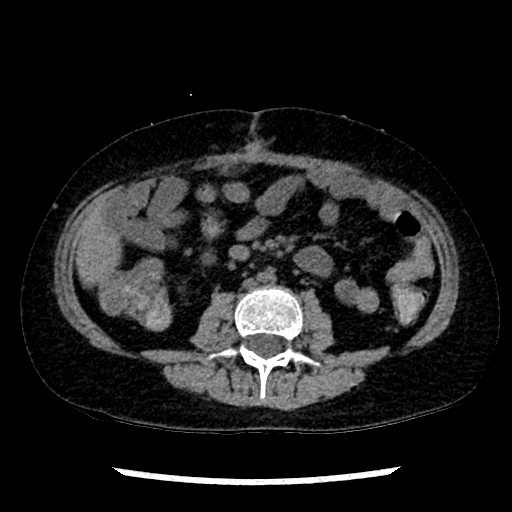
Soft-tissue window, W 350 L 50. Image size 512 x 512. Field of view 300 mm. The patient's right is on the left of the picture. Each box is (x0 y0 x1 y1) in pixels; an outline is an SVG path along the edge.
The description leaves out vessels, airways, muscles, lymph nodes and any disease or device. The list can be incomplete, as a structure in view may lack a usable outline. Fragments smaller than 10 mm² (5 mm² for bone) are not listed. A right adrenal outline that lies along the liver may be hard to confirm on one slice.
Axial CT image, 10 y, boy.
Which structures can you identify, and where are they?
| Organ or tissue | Where |
|---|---|
| Liver | outline M94 211L97 212L100 232L105 237L116 241L120 245L121 257L113 268L91 287L87 288L82 283L77 271L76 250L81 231Z |
| Small intestine | outline M162 177L182 178L189 183L185 194L176 205L177 208H185L189 212V219L182 225L163 230L167 235L175 237V248L152 251L103 233L98 209L105 200L136 182Z; outline M317 168L360 176L404 196L429 237L432 276L387 283L388 269L396 261L407 258L415 243L405 239L394 225L382 221L379 212L372 210L362 197L338 199L337 222L334 225L323 224L317 211L330 198V193L325 187L319 188L308 180L301 191L290 196L278 214L262 216L269 223L258 236L247 240L235 238L234 234L244 223L261 214L256 207V197L284 176Z; (294 245 333 277); (334 280 379 312) |
| Large intestine | outline M148 256L161 259L165 266L164 279L172 309V321L162 332L145 329L130 317L109 315L101 309L96 297V286L105 275L115 269L128 271L137 259Z; (176 280 190 301); (194 180 250 203); (199 246 217 267); (200 206 228 241); (390 282 429 327) |
| Bones | (207 348 236 360); outline M270 289L286 292L299 303L302 324L298 333L290 339L283 335L265 331L242 335L238 330L236 309L240 302L254 291Z; outline M241 347L253 352L265 360L276 356L280 353H283L289 349L295 354H299L314 362H317L319 365L309 363L301 359L296 360L293 357H291L284 366H273L267 375L265 382V392L263 397H261V382L259 370L257 367L247 363L244 360L240 351Z |
| Skin surface | outline M282 106L332 112L376 126L420 152L451 185L487 252L499 299L497 337L472 389L455 404L433 413L380 427L338 433L170 431L124 423L79 409L58 397L39 376L26 349L20 319V294L26 261L36 234L69 178L100 149L143 126L202 110H262Z |